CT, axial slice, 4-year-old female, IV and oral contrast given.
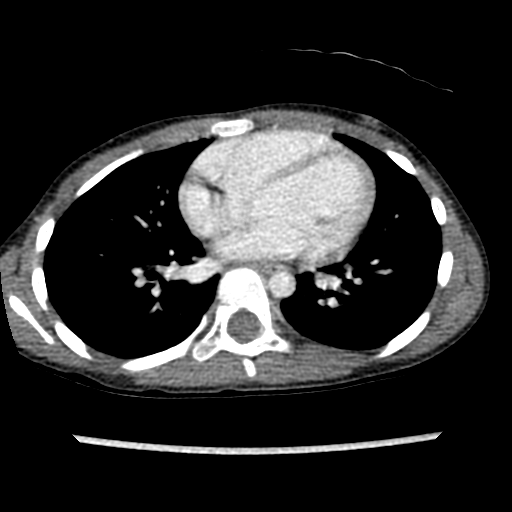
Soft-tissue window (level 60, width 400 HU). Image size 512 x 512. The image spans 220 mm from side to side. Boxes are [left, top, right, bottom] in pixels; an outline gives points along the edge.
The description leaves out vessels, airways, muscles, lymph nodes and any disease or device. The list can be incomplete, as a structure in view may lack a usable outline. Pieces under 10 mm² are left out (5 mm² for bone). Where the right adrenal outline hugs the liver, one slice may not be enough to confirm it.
Outlined structures:
Right lung at outline 185,144 197,147 179,179 176,205 202,252 193,255 186,263 172,257 166,263 136,262 129,272 136,288 147,287 149,290 154,310 161,307 161,298 173,282 188,286 211,283 211,301 185,337 162,349 132,355 99,349 68,325 50,297 45,259 54,230 75,202 118,168 148,154; 41.3 cm². Heart at outline 278,130 299,130 325,136 364,163 372,177 373,196 363,225 343,249 311,262 234,258 212,250 195,236 182,213 180,189 190,166 202,152 222,140; 38.4 cm². Spinal canal: [227, 310, 259, 342]. Esophagus: [250, 261, 273, 277]. Left lung: outline 348,139 379,151 415,179 429,201 440,233 435,283 422,310 385,342 363,348 342,347 310,337 298,330 282,309 282,303 303,282 317,290 316,302 330,309 342,304 340,296 347,284 360,285 363,282 358,274 361,267 354,261 353,252 368,230 376,204 377,182 371,166 346,142; 27.8 cm². Bones at outline 11,295 18,298 24,304 33,318 43,330 52,338 52,343 47,342 26,319 19,315 11,307 9,302 9,298; [31, 267, 46, 309]; [36, 219, 53, 251]; [55, 322, 89, 358]; outline 139,150 141,151 140,153 115,167 84,192 79,195 77,194 79,189 90,178 106,166 117,159; outline 204,317 206,319 204,326 193,337 183,355 159,365 142,370 131,370 123,367 123,365 129,361 156,354 178,345 195,331 202,322; outline 239,268 250,269 260,277 261,289 269,302 271,327 274,333 287,344 287,349 268,349 255,355 219,349 200,361 194,357 193,350 214,325 218,307 225,304 219,297 220,285 230,271 with a hole 240,307 252,311 264,327 259,337 246,344 239,344 226,332 228,318; [211, 118, 251, 136]; [243, 359, 255, 376]; outline 426,312 429,314 428,320 422,330 413,339 399,349 387,355 380,355 395,337 407,329 420,316; [387, 150, 415, 173]; [432, 197, 446, 224]; [438, 251, 453, 286]. The skin surface is at outline 284,102 342,108 383,122 410,141 451,189 481,239 489,267 489,288 484,307 473,325 457,341 412,367 336,387 285,393 120,391 45,367 22,352 1,305 1,238 26,217 69,164 107,140 150,122.